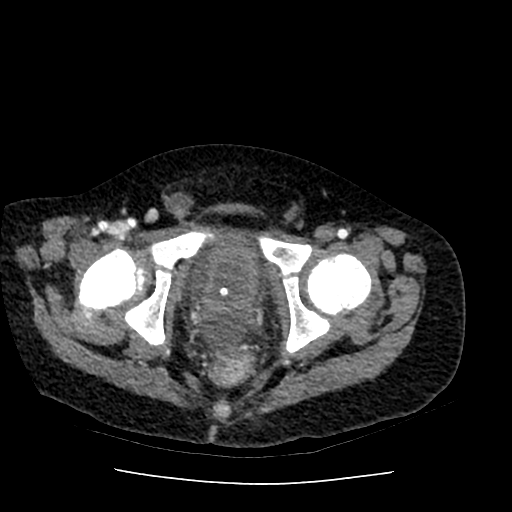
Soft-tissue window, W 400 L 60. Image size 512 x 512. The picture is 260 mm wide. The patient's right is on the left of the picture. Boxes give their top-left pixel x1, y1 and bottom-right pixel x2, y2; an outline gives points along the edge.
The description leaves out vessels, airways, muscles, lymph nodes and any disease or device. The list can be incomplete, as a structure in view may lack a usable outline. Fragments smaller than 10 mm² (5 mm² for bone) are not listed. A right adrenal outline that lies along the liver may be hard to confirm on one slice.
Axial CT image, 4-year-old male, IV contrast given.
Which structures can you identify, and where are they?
| Organ or tissue | Where |
|---|---|
| Urinary bladder | outline [225, 236, 234, 236, 244, 240, 253, 248, 257, 257, 258, 286, 255, 300, 252, 307, 242, 313, 230, 314, 214, 311, 205, 306, 201, 299, 202, 273, 208, 251, 218, 239] |
| Rectum | x1=207 y1=346 x2=257 y2=390 |
| Right proximal femur | outline [117, 248, 126, 252, 135, 266, 143, 270, 143, 288, 128, 300, 110, 307, 104, 309, 86, 307, 78, 299, 81, 281, 85, 272, 92, 264] |
| Left proximal femur | outline [330, 255, 348, 255, 356, 259, 365, 268, 370, 281, 367, 296, 357, 305, 342, 312, 324, 311, 312, 301, 308, 292, 308, 279, 311, 272, 319, 262] |
| Other bones | outline [157, 270, 170, 274, 170, 285, 163, 311, 164, 339, 162, 343, 155, 345, 151, 344, 129, 325, 125, 320, 125, 315, 129, 310, 152, 295, 156, 287]; outline [190, 232, 199, 232, 206, 235, 193, 255, 186, 258, 178, 258, 173, 263, 170, 269, 158, 264, 154, 260, 152, 254, 153, 245]; outline [264, 237, 287, 243, 308, 245, 311, 248, 311, 251, 308, 258, 298, 271, 290, 272, 287, 275, 284, 275, 282, 273, 281, 268, 265, 256, 260, 243, 260, 239]; outline [290, 277, 296, 277, 298, 279, 298, 293, 302, 304, 308, 310, 327, 320, 329, 324, 325, 333, 293, 352, 290, 352, 286, 348, 286, 342, 290, 332, 290, 310, 283, 282, 285, 278] |
| Skin surface | outline [202, 144, 254, 146, 303, 158, 427, 224, 446, 240, 457, 258, 463, 279, 465, 328, 459, 363, 438, 396, 409, 415, 340, 435, 301, 439, 262, 449, 231, 449, 122, 431, 53, 399, 37, 386, 19, 351, 1, 300, 1, 214, 20, 200, 83, 192, 147, 158] |